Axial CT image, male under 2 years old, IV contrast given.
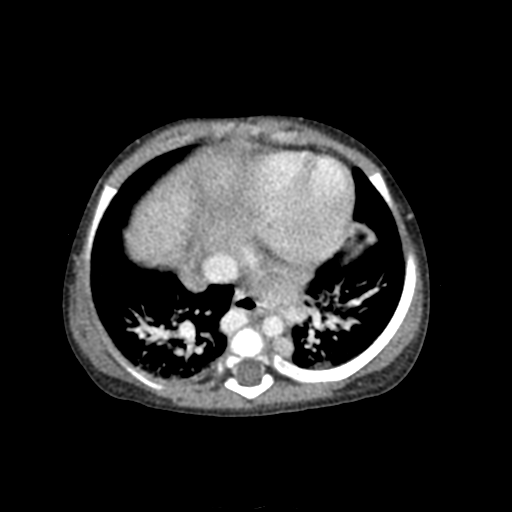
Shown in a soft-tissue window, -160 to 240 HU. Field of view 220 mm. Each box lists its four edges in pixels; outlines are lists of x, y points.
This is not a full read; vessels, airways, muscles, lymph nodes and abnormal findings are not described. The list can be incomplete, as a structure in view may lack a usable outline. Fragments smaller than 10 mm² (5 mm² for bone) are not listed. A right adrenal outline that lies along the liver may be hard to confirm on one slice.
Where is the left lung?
Outline (354, 167) (359, 168) (378, 191) (397, 226) (404, 259) (401, 294) (385, 327) (361, 352) (342, 363) (325, 362) (301, 367) (292, 358) (297, 329) (306, 328) (305, 346) (310, 348) (319, 343) (318, 332) (348, 329) (355, 321) (328, 309) (330, 305) (334, 308) (340, 305) (337, 289) (315, 294) (311, 291) (320, 270) (337, 260) (346, 262) (356, 257) (376, 241) (375, 234) (355, 217).
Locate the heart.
Outline (275, 151) (307, 151) (331, 156) (347, 168) (351, 177) (351, 229) (339, 246) (311, 270) (295, 265) (267, 247) (255, 235) (250, 224) (247, 169) (259, 157).
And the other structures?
Spinal canal: left=238, top=360, right=260, bottom=385
Right lung: outline (182, 149) (186, 150) (182, 159) (158, 177) (132, 206) (121, 238) (124, 253) (130, 261) (144, 269) (171, 272) (191, 292) (202, 292) (212, 284) (230, 286) (233, 290) (229, 306) (217, 323) (218, 331) (226, 341) (223, 351) (187, 376) (162, 375) (127, 358) (100, 320) (90, 279) (96, 232) (122, 185) (148, 163) with a hole (186, 318) (199, 331) (208, 331) (212, 336) (203, 353) (188, 360) (165, 346) (139, 338) (133, 331) (140, 320) (169, 327) (174, 320)
Esophagus: left=233, top=296, right=265, bottom=314
Liver: outline (210, 146) (224, 146) (238, 153) (243, 171) (244, 207) (215, 214) (206, 220) (188, 239) (171, 265) (156, 266) (136, 260) (126, 243) (126, 233) (141, 204) (179, 165)
Bones: outline (106, 186) (113, 188) (115, 192) (101, 212) (90, 242) (89, 239) (92, 226) (102, 194); left=128, top=368, right=160, bottom=388; left=225, top=375, right=272, bottom=398; outline (245, 328) (249, 328) (259, 335) (262, 346) (258, 352) (267, 357) (269, 362) (268, 363) (265, 363) (257, 359) (258, 355) (255, 354) (252, 356) (243, 356) (231, 367) (227, 364) (227, 360) (230, 356) (240, 356) (233, 351) (231, 343) (235, 335) (240, 330); outline (410, 258) (414, 265) (415, 284) (407, 311) (388, 342) (369, 361) (348, 376) (330, 381) (301, 381) (278, 370) (274, 365) (274, 357) (277, 355) (284, 362) (299, 369) (315, 371) (337, 368) (363, 353) (382, 334) (398, 307) (404, 290) (408, 260); left=370, top=173, right=389, bottom=201
Skin surface: outline (264, 114) (308, 118) (341, 130) (365, 146) (397, 185) (417, 224) (428, 269) (428, 322) (415, 362) (397, 384) (377, 395) (273, 415) (222, 417) (179, 413) (128, 401) (106, 392) (93, 381) (74, 354) (63, 318) (63, 288) (70, 253) (100, 178) (131, 143) (170, 122) (194, 117)